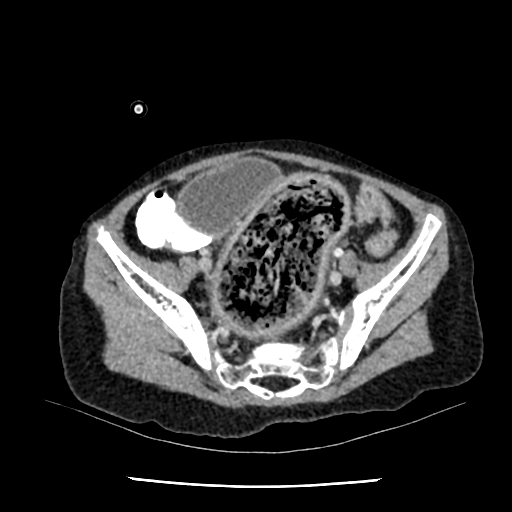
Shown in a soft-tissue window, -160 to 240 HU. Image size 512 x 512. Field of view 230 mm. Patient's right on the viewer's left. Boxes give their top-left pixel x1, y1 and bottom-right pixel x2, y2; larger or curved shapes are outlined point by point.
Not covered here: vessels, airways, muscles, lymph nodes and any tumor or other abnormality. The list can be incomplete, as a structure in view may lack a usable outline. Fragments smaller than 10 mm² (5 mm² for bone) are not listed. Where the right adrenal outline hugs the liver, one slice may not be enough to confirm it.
CT, axial slice, 3-year-old girl, IV contrast given.
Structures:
Small intestine: outline [163, 184, 166, 185, 166, 192, 174, 200, 175, 213, 178, 218, 190, 229, 211, 238, 210, 244, 195, 251, 183, 253, 165, 247, 151, 248, 140, 241, 135, 228, 136, 212, 149, 191]
Urinary bladder: outline [246, 156, 263, 158, 273, 163, 281, 173, 276, 183, 221, 235, 209, 235, 187, 224, 177, 210, 177, 201, 186, 184, 211, 168]
Rectum: outline [297, 172, 319, 172, 341, 183, 350, 200, 349, 226, 331, 246, 325, 285, 308, 317, 285, 335, 252, 340, 226, 324, 214, 307, 212, 286, 216, 264, 248, 211, 281, 178]
Large intestine: x1=353 y1=182 x2=400 y2=258
Skeleton: outline [102, 226, 115, 244, 140, 269, 190, 305, 206, 335, 210, 369, 202, 367, 195, 360, 184, 342, 130, 287, 97, 240, 98, 230]; outline [332, 338, 337, 344, 338, 355, 337, 361, 330, 367, 333, 373, 328, 383, 316, 389, 307, 387, 291, 397, 281, 397, 276, 394, 299, 384, 301, 381, 297, 377, 281, 374, 252, 377, 249, 380, 252, 385, 273, 394, 265, 399, 243, 385, 234, 388, 224, 386, 216, 371, 219, 365, 215, 357, 216, 352, 228, 365, 245, 365, 255, 357, 254, 351, 257, 348, 268, 343, 290, 344, 301, 348, 299, 355, 293, 360, 315, 371, 326, 364, 323, 346, 331, 347]; outline [428, 214, 435, 216, 441, 224, 422, 260, 382, 310, 354, 361, 341, 369, 340, 357, 343, 339, 354, 318, 353, 301, 363, 291, 377, 284, 405, 257, 416, 242]
Outer skin contour: outline [266, 139, 297, 139, 328, 146, 436, 196, 454, 212, 471, 250, 482, 331, 482, 355, 474, 373, 457, 385, 431, 391, 396, 409, 284, 423, 238, 439, 179, 434, 125, 421, 81, 402, 71, 391, 64, 375, 58, 326, 64, 277, 74, 242, 84, 223, 134, 180, 176, 154, 209, 144]